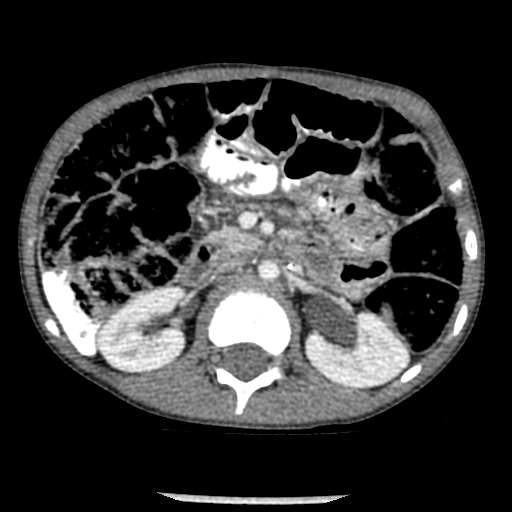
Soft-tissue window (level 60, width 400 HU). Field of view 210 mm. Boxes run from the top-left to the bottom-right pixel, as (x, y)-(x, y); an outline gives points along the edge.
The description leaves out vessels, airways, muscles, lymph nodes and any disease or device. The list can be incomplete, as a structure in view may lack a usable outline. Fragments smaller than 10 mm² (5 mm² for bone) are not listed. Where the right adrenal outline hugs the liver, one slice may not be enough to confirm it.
Pediatric CT, axial slice, 6-year-old male, with intravenous and oral contrast.
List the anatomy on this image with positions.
- Large bowel: outline (190, 80) (203, 82) (208, 104) (216, 116) (211, 131) (195, 154) (195, 164) (203, 183) (195, 243) (173, 280) (131, 296) (100, 322) (94, 336) (95, 352) (89, 357) (83, 356) (73, 347) (56, 320) (40, 279) (37, 238) (48, 185) (74, 143) (110, 110) (153, 88); outline (386, 106) (397, 108) (427, 139) (461, 224) (464, 249) (461, 293) (443, 337) (434, 348) (422, 354) (416, 353) (382, 315) (364, 302) (367, 292) (392, 269) (388, 248) (394, 227) (382, 213) (364, 201) (359, 188) (360, 175)
- Right kidney: outline (166, 286) (177, 286) (185, 293) (173, 311) (154, 318) (148, 327) (155, 333) (166, 327) (173, 318) (182, 320) (184, 344) (180, 354) (152, 370) (127, 372) (114, 368) (96, 345) (99, 328) (133, 298)
- Duodenum: (180, 241)-(222, 286)
- Small bowel: outline (248, 76) (273, 76) (314, 83) (367, 98) (380, 107) (376, 132) (365, 150) (355, 186) (362, 203) (391, 226) (386, 248) (390, 265) (357, 298) (348, 298) (304, 281) (279, 259) (274, 251) (275, 243) (294, 226) (306, 222) (302, 213) (287, 199) (243, 198) (226, 208) (202, 205) (207, 183) (198, 164) (198, 155) (218, 117) (210, 103) (206, 85) (211, 79)
- Pancreas: (208, 226)-(259, 255)
- Vertebral canal: (224, 344)-(266, 379)
- Left kidney: outline (359, 311) (375, 313) (405, 344) (409, 353) (409, 362) (401, 373) (390, 381) (373, 387) (349, 387) (329, 380) (311, 364) (304, 347) (306, 338) (317, 332) (342, 350) (351, 348) (358, 335) (356, 314)
- Bone: (45, 319)-(58, 335); outline (249, 290) (272, 298) (286, 315) (290, 329) (289, 340) (277, 355) (254, 342) (241, 341) (217, 346) (210, 339) (208, 328) (216, 308) (229, 295); outline (274, 367) (278, 369) (280, 377) (274, 379) (269, 384) (261, 386) (254, 390) (247, 399) (241, 413) (236, 413) (236, 391) (230, 385) (218, 381) (216, 370) (219, 368) (223, 369) (238, 380) (248, 382); (401, 365)-(420, 382); (449, 180)-(461, 191); (453, 305)-(467, 335); (465, 230)-(477, 259)
- Body surface (skin): outline (210, 64) (334, 71) (401, 86) (419, 95) (435, 110) (461, 155) (473, 186) (484, 234) (484, 284) (477, 315) (462, 346) (433, 379) (374, 417) (342, 426) (290, 431) (212, 427) (165, 419) (130, 405) (77, 373) (53, 352) (32, 320) (20, 281) (18, 223) (28, 182) (49, 139) (77, 109) (114, 88)